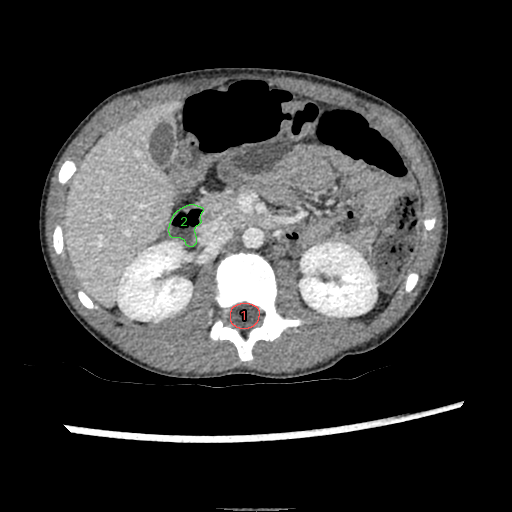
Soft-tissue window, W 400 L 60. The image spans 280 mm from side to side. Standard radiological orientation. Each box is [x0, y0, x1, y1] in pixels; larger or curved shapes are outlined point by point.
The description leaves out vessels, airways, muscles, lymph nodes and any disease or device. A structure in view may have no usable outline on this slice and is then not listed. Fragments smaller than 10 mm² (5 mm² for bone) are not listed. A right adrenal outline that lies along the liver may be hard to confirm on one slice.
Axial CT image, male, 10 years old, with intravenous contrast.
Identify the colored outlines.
1: spinal canal
2: duodenum
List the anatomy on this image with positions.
Spinal canal: [230, 303, 259, 328]
Liver: outline 173,101 182,104 152,126 146,142 150,164 165,174 171,185 169,216 160,233 124,266 115,284 114,303 107,308 83,286 71,263 66,239 66,199 82,163 105,134 154,106
Gallbladder: [148, 119, 177, 169]
Pancreas: outline 215,193 223,193 233,197 240,211 245,215 255,215 258,223 256,225 249,226 240,230 234,228 227,221 221,218 212,219 202,223 203,220 201,216 204,213 205,208 202,204 198,202 203,198
Duodenum: [168, 204, 203, 246]
Small intestine: outline 336,108 359,112 383,133 400,154 417,186 403,189 391,198 373,239 369,260 355,246 340,240 313,243 293,258 287,252 280,225 299,221 312,224 318,218 334,218 337,215 335,210 353,208 360,195 355,193 340,200 341,178 337,175 333,187 306,188 295,204 294,214 275,214 256,190 239,192 220,181 218,163 231,154 269,142 305,141 315,135 322,113
Large intestine: outline 244,79 265,80 271,88 285,89 297,99 317,102 320,110 314,133 296,141 287,138 266,141 219,157 208,167 201,184 175,204 168,172 182,140 185,100 200,90; outline 412,190 419,196 419,245 413,261 399,285 392,293 384,293 378,286 371,263 374,244 393,200 399,194
Right kidney: outline 171,240 178,240 186,254 154,279 176,275 189,281 192,294 188,304 177,313 160,321 137,321 128,317 120,309 117,301 117,289 123,272 143,251
Left kidney: outline 332,241 342,242 357,250 368,263 375,278 375,303 361,315 333,316 322,313 311,307 300,292 299,282 303,275 300,266 302,255 312,246
Bones: [53, 226, 63, 253]; [58, 161, 76, 183]; [78, 291, 94, 308]; outline 240,253 255,254 267,262 275,279 276,313 283,319 300,321 296,326 285,328 273,340 257,340 251,349 252,358 245,361 238,355 233,342 219,338 215,340 210,336 213,326 218,321 225,327 234,329 244,341 254,328 263,324 266,312 259,306 244,300 225,308 216,299 219,293 217,281 219,266 228,256; [406, 273, 417, 291]; [424, 219, 435, 229]
Skin surface: outline 213,68 290,70 337,80 396,108 425,141 437,166 445,195 445,250 435,279 419,306 378,346 302,377 274,379 232,375 208,379 171,378 143,369 107,348 77,320 60,296 43,256 39,213 48,172 64,142 95,107 116,92 173,74